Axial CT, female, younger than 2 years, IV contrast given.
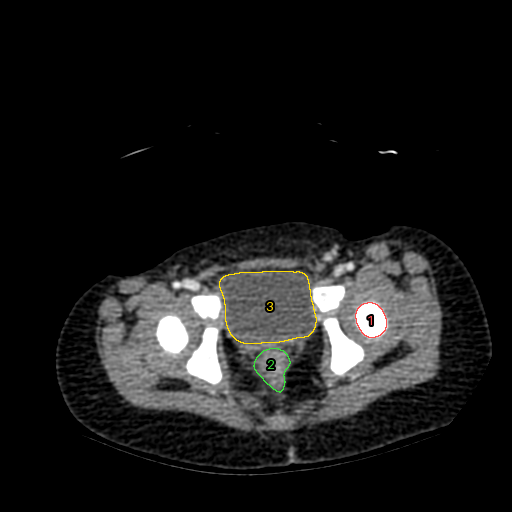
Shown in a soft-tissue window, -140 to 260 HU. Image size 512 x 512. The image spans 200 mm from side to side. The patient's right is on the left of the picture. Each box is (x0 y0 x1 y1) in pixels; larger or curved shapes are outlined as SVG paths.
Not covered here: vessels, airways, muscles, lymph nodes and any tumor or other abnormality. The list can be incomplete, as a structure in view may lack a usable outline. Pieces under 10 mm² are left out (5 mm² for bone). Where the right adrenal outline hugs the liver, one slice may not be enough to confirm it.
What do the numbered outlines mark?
1: head of the left femur
2: rectum
3: bladder
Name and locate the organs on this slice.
| Label | Position |
|---|---|
| Head of the right femur | outline M168 315L175 316L179 319L188 337L185 345L178 353H174L164 349L157 337L158 324L163 317Z |
| Bladder | outline M262 271H299L307 276L316 317L315 327L308 336L279 342L243 343L230 334L225 321L220 279L228 274Z |
| Rectum | outline M269 348H278L283 350L287 354L290 361L283 375L285 382L283 389L280 392L276 391L267 384L256 372L253 366L256 357L263 350Z |
| Head of the left femur | outline M367 302L377 304L382 309L386 318L385 330L380 335L375 337H368L364 335L356 323L355 313L357 308L361 304Z |
| Remaining bones | outline M207 327H214L217 329L216 354L221 372V379L214 384L195 375H192L188 372L186 367L188 360L202 343L203 334Z; (191 295 220 319); outline M323 286H342L344 288V295L340 300L338 306L325 312L321 311L313 300L314 288Z; outline M327 318H335L342 333L350 340L359 345L363 350L362 359L342 374L335 373L330 367L332 345L330 342V337L324 325V321Z |
| Body surface (skin) | outline M285 221L329 226L352 238L368 236L395 224L410 225L431 232L456 252L479 290L491 332L492 351L473 391L448 424L349 463L265 475H220L172 467L124 453L105 445L73 417L58 388L54 356L60 328L74 302L87 288L110 274H129L149 268L184 246L234 230Z |